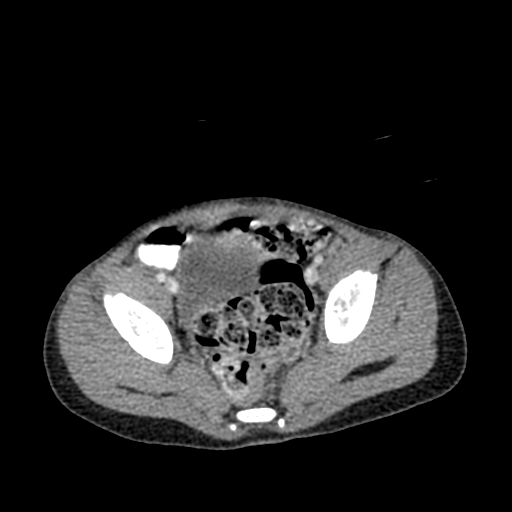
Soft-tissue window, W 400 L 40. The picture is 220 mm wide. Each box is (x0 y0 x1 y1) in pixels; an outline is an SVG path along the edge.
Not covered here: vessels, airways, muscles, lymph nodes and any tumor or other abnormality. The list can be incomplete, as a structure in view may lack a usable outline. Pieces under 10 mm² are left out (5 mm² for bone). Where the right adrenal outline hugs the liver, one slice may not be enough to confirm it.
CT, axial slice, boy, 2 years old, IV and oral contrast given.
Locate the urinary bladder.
Outline M209 240L233 242L249 251L258 260L257 276L253 285L213 301L198 313L195 320L189 321L180 310L182 266L189 249L194 244Z; about 8.0 cm² on this slice.
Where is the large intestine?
At (136 223 194 271); outline M237 213L271 214L323 222L342 238L339 246L322 251L303 270V277L314 290L319 306L313 333L303 342L294 361L275 370L264 400L245 408L230 402L187 339L188 329L208 307L249 290L258 282L261 264L251 249L233 239L209 235L205 230L209 222Z; about 33.6 cm² on this slice.
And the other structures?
- Skeleton: outline M118 293H122L149 308L164 322L172 338V356L167 363L156 362L144 357L129 344L114 326L106 311L104 297L107 294L114 296Z; (237 408 275 421); outline M357 270L368 271L377 277L369 317L363 329L350 341L345 343L331 342L326 334L324 324L325 307L329 293L340 280Z
- Outer skin contour: outline M237 196H267L312 206L391 233L416 248L442 277L463 325L466 359L456 383L430 401L380 419L322 435L236 449H200L135 441L102 429L68 409L52 389L44 364L46 327L67 284L121 238L170 210L197 200Z